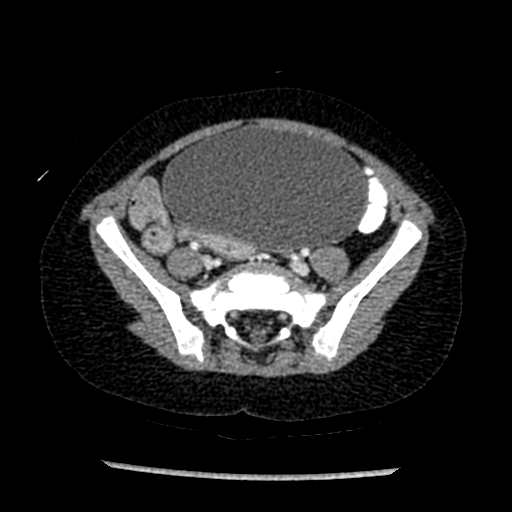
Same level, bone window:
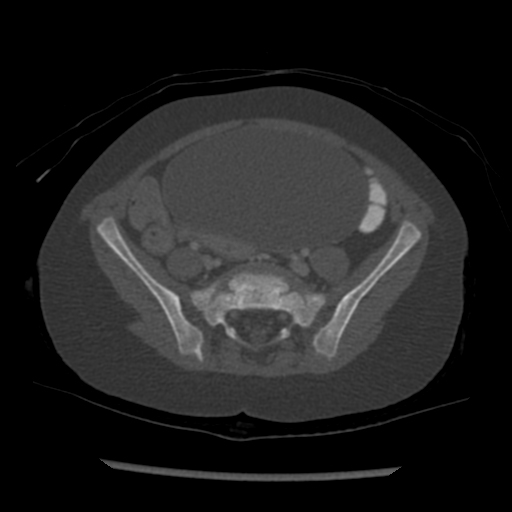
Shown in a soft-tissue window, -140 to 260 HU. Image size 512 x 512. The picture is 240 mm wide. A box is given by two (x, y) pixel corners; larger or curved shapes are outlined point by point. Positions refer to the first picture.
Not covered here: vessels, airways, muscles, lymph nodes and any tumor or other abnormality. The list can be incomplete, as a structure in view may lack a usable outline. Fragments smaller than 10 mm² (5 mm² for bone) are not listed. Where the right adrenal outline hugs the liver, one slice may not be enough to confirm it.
Axial CT image, male, 4 years old, IV and oral contrast given.
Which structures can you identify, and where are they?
Small intestine: outline (366, 168) (369, 168) (374, 172) (386, 191) (386, 204) (383, 217) (378, 226) (369, 232) (360, 229) (360, 226) (366, 216) (370, 197) (370, 177). Large intestine: outline (146, 176) (151, 176) (158, 182) (160, 198) (175, 233) (176, 226) (178, 226) (193, 233) (230, 238) (256, 247) (258, 249) (256, 256) (247, 260) (224, 257) (207, 248) (199, 240) (191, 238) (176, 241) (169, 251) (161, 254) (145, 249) (141, 241) (142, 232) (130, 221) (129, 205) (136, 186). The urinary bladder is at outline (247, 128) (297, 132) (336, 146) (358, 161) (367, 176) (368, 195) (365, 212) (356, 227) (330, 243) (272, 249) (180, 224) (164, 197) (164, 177) (169, 163) (195, 144). Skeleton at outline (110, 216) (135, 258) (155, 280) (179, 297) (184, 317) (201, 332) (203, 339) (201, 344) (203, 359) (201, 361) (194, 354) (180, 352) (172, 327) (155, 296) (98, 233) (97, 226) (104, 218); outline (245, 270) (282, 276) (288, 284) (289, 292) (295, 291) (302, 296) (307, 293) (321, 294) (325, 302) (308, 326) (294, 323) (292, 315) (281, 309) (230, 309) (225, 312) (224, 320) (235, 331) (237, 339) (233, 339) (226, 333) (221, 323) (211, 325) (207, 321) (203, 311) (192, 302) (190, 294) (208, 288) (216, 282) (217, 293) (229, 292) (231, 290) (228, 282) (233, 276); (278, 328)-(289, 339); outline (405, 220) (411, 222) (420, 231) (420, 238) (360, 299) (339, 339) (336, 353) (329, 359) (325, 355) (317, 353) (312, 344) (314, 336) (331, 319) (342, 297) (359, 284) (379, 263) (393, 243). The outer skin contour is at outline (269, 86) (314, 90) (363, 110) (406, 144) (451, 198) (465, 229) (466, 252) (461, 315) (446, 359) (424, 386) (395, 403) (301, 422) (271, 421) (246, 415) (181, 415) (97, 389) (81, 378) (60, 355) (42, 311) (39, 257) (60, 208) (90, 166) (124, 132) (154, 110) (185, 98).